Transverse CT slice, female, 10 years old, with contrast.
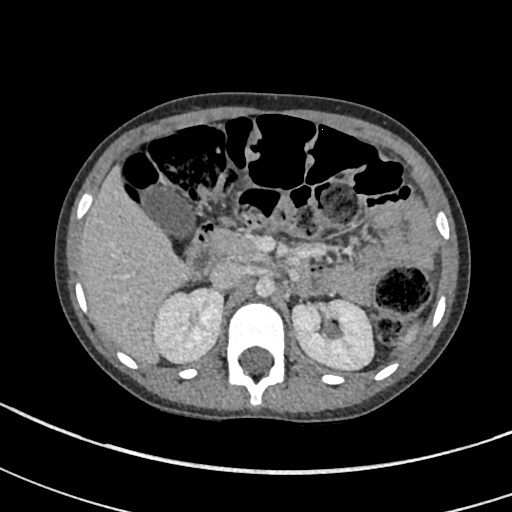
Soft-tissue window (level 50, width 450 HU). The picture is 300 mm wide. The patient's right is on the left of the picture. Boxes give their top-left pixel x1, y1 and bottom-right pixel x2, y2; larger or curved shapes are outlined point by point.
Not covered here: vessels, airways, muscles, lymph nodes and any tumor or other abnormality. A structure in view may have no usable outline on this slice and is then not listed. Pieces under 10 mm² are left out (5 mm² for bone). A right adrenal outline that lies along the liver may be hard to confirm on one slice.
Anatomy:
Liver: outline [116, 164, 122, 191, 169, 241, 174, 254, 183, 261, 189, 280, 171, 290, 154, 312, 151, 342, 160, 359, 152, 365, 138, 361, 106, 335, 89, 308, 81, 280, 80, 245, 84, 224, 104, 179]; 41.4 cm²
Large intestine: outline [266, 112, 302, 116, 368, 140, 389, 157, 399, 158, 404, 163, 405, 179, 395, 191, 365, 197, 361, 214, 354, 223, 328, 230, 317, 239, 298, 238, 280, 232, 269, 234, 248, 227, 234, 216, 229, 199, 197, 206, 171, 187, 154, 185, 143, 192, 140, 208, 122, 188, 121, 161, 142, 142, 185, 125]; outline [399, 264, 415, 264, 421, 267, 431, 280, 433, 293, 427, 306, 410, 323, 398, 342, 392, 347, 386, 347, 380, 343, 375, 332, 377, 310, 373, 303, 373, 287, 383, 272]; 93.6 cm²
Gallbladder: outline [152, 188, 164, 188, 172, 191, 194, 212, 196, 222, 187, 236, 184, 238, 178, 238, 167, 233, 156, 225, 144, 211, 142, 206, 144, 195]; 6.4 cm²
Right kidney: outline [198, 287, 213, 288, 223, 296, 219, 335, 213, 347, 203, 356, 186, 364, 173, 363, 167, 360, 154, 344, 152, 331, 154, 319, 160, 305, 171, 293, 176, 291, 189, 293]; 14.9 cm²
Duodenum: outline [208, 220, 218, 227, 213, 239, 212, 246, 213, 250, 217, 253, 217, 257, 209, 272, 205, 276, 198, 280, 193, 280, 186, 274, 186, 254, 194, 232, 202, 222]; 4.9 cm²
Pancreas: outline [222, 228, 237, 232, 248, 238, 256, 246, 257, 251, 259, 253, 266, 253, 268, 255, 267, 260, 264, 262, 254, 262, 246, 260, 243, 261, 220, 251, 217, 251, 214, 248, 215, 239, 219, 230]; 3.9 cm²
Spinal canal: outline [255, 346, 260, 346, 267, 349, 271, 355, 270, 366, 265, 372, 259, 374, 252, 374, 248, 372, 241, 363, 242, 353, 246, 349]
Left kidney: outline [336, 299, 344, 299, 357, 305, 365, 312, 371, 324, 374, 356, 371, 362, 361, 369, 348, 371, 324, 365, 310, 358, 296, 339, 291, 311, 294, 305, 304, 302, 312, 303, 319, 314, 318, 332, 329, 340, 339, 338, 343, 333, 339, 322, 330, 315, 327, 305, 329, 301]; 14.5 cm²
Small intestine: outline [406, 183, 419, 193, 433, 220, 438, 243, 434, 269, 429, 271, 418, 263, 407, 261, 386, 267, 373, 280, 370, 308, 340, 295, 298, 295, 295, 282, 304, 264, 320, 262, 329, 266, 376, 239, 376, 232, 366, 219, 365, 199, 396, 192]; 27.1 cm²
Spleen: outline [420, 316, 422, 317, 422, 322, 417, 334, 410, 344, 401, 353, 393, 357, 391, 355, 392, 351, 403, 338, 412, 324]; 1.5 cm²
Bones: x1=76 y1=284 x2=86 y2=311; x1=77 y1=194 x2=92 y2=217; x1=117 y1=352 x2=137 y2=368; x1=179 y1=369 x2=196 y2=378; outline [249, 304, 263, 304, 271, 308, 279, 316, 283, 330, 283, 379, 268, 385, 262, 392, 261, 402, 258, 404, 251, 403, 251, 395, 244, 385, 232, 384, 229, 381, 227, 348, 230, 322, 239, 309] with a hole [252, 345, 266, 348, 275, 360, 269, 375, 257, 384, 254, 384, 243, 373, 237, 362, 238, 355]; x1=322 y1=374 x2=343 y2=384; x1=375 y1=363 x2=397 y2=379; x1=433 y1=297 x2=445 y2=325; x1=436 y1=212 x2=449 y2=238
Skin surface: outline [213, 92, 322, 96, 378, 110, 398, 121, 419, 139, 441, 168, 457, 198, 467, 228, 471, 260, 467, 300, 459, 324, 446, 347, 420, 377, 385, 404, 358, 418, 320, 425, 267, 419, 215, 421, 156, 409, 122, 387, 95, 362, 64, 314, 54, 273, 56, 227, 66, 194, 85, 161, 112, 132, 142, 112, 176, 98]